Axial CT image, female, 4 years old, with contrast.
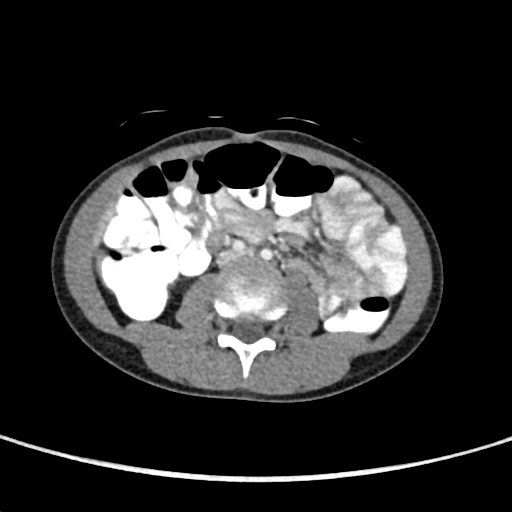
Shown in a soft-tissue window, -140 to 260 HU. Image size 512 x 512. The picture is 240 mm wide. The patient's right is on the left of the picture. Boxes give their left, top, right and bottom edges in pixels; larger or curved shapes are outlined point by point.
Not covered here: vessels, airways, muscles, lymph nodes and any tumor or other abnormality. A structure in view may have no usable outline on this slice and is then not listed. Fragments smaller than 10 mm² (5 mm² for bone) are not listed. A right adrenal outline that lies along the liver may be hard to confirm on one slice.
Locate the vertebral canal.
At left=234, top=319, right=262, bottom=341.
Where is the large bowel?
Outline (155, 245) (166, 246) (173, 251) (178, 270) (168, 288) (161, 314) (153, 319) (141, 321) (127, 316) (122, 311) (112, 290) (105, 282) (100, 267) (104, 257) (112, 249) (148, 248); outline (234, 141) (264, 142) (316, 164) (326, 165) (334, 174) (333, 184) (325, 193) (315, 194) (307, 209) (294, 215) (280, 216) (266, 206) (251, 209) (235, 198) (204, 163) (207, 151); left=324, top=295, right=390, bottom=333.
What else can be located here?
Liver: left=94, top=203, right=114, bottom=247
Small bowel: outline (181, 157) (198, 158) (206, 171) (248, 210) (267, 208) (280, 218) (308, 211) (315, 196) (324, 195) (332, 189) (337, 176) (346, 174) (353, 177) (382, 207) (387, 221) (396, 224) (402, 234) (407, 272) (401, 290) (395, 295) (366, 295) (321, 320) (318, 300) (309, 280) (287, 267) (287, 259) (298, 255) (324, 271) (317, 254) (333, 256) (336, 247) (322, 235) (317, 223) (313, 225) (308, 241) (278, 231) (250, 245) (228, 233) (207, 268) (192, 277) (180, 273) (176, 251) (164, 243) (108, 248) (104, 238) (118, 198) (128, 182) (148, 166)
Bone: outline (234, 286) (246, 294) (263, 294) (266, 297) (265, 306) (258, 312) (243, 311) (232, 317) (221, 315) (217, 311) (215, 304) (218, 301) (227, 304) (233, 304); outline (223, 334) (232, 336) (246, 344) (251, 344) (263, 338) (268, 338) (273, 341) (274, 347) (272, 349) (265, 349) (258, 352) (254, 356) (247, 372) (245, 373) (238, 353) (232, 347) (222, 346) (218, 342) (219, 336); left=264, top=308, right=283, bottom=319
Body surface (skin): outline (205, 126) (220, 126) (247, 136) (281, 128) (306, 132) (365, 160) (411, 196) (437, 240) (443, 284) (433, 323) (420, 344) (406, 358) (377, 377) (328, 397) (300, 402) (246, 401) (188, 395) (146, 383) (104, 360) (78, 337) (58, 305) (51, 275) (54, 239) (68, 208) (97, 175) (119, 160) (173, 134)